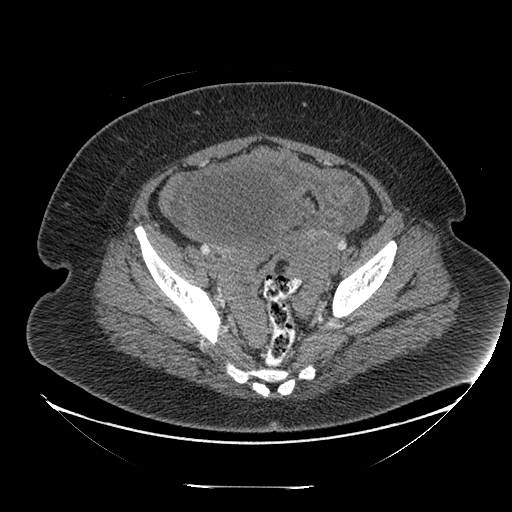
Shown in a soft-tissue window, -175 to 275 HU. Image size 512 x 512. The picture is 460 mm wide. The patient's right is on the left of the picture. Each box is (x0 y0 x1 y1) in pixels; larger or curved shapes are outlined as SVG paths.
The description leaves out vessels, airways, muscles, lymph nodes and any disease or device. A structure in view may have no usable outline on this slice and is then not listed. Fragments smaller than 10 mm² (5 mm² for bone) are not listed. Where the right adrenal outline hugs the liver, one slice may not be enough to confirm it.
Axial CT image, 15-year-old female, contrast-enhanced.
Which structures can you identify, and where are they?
| Label | Position |
|---|---|
| Urinary bladder | outline M243 163L267 168L279 175L288 186L293 202L292 215L281 235L263 247L246 252L205 240L183 208L184 192L193 176Z |
| Large intestine | (263 256 301 329) |
| Rectum | (265 330 294 367) |
| Bones | outline M139 226L146 233L148 241L158 256L176 274L190 284L199 287L208 296L220 319L215 342L213 343L198 331L154 280L142 255L140 242L135 232V229Z; outline M229 364L245 373L266 370L284 371L287 373V375L282 379L271 378L267 380L257 375L249 373L247 379L241 383L237 381L228 372L227 367Z; outline M254 383L263 384L268 389L269 393L265 396L259 393L253 388L252 385Z; (278 380 294 394); (299 366 314 378); outline M390 241L396 244V252L390 269L381 285L352 312L345 316L337 317L333 312L332 304L338 285L377 254Z |
| Skin surface | outline M280 80L330 86L377 104L418 132L452 173L465 202L464 216L454 228L456 234L488 257L510 283L500 332L492 354L476 380L467 387L427 397L347 429L294 437L258 438L301 434H217L247 438L183 431L137 417L89 395L40 364L27 344L28 317L36 302L56 288L65 276L42 261L37 250V238L52 193L79 149L109 122L148 102L203 86Z |